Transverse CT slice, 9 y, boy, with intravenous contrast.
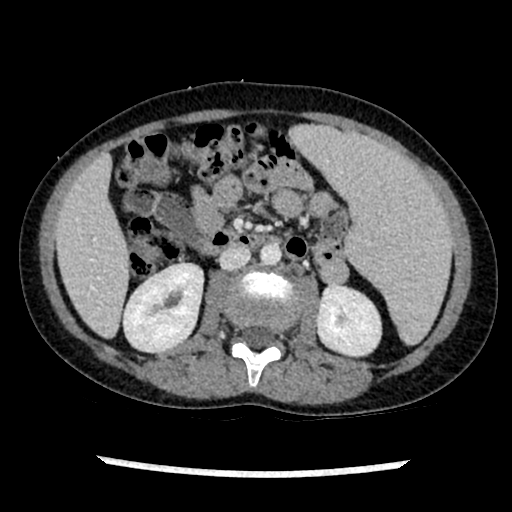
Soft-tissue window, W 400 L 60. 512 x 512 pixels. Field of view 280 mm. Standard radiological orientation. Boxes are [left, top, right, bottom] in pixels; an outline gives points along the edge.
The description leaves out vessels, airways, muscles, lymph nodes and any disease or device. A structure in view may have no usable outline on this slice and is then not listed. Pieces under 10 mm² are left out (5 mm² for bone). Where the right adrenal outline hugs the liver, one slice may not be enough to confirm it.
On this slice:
[{"structure": "spinal canal", "location": ["[242, 326, 273, 348]"]},
{"structure": "liver", "location": ["outline 102,153 107,153 111,159 107,201 123,238 128,262 123,304 116,332 110,339 89,326 74,305 64,283 56,247 56,227 64,201 82,171"], "area": "26.8 cm²"},
{"structure": "spleen", "location": ["outline 298,122 355,132 386,144 411,161 437,193 451,226 453,250 441,303 431,325 418,342 408,344 400,338 386,297 349,260 346,239 354,226 350,206 290,137 288,127"], "area": "53.5 cm²"},
{"structure": "duodenum", "location": ["outline 222,227 242,234 275,234 280,236 283,240 281,242 269,241 255,249 251,249 238,243 232,244 217,255 203,255 201,249 210,234"], "area": "3.6 cm²"},
{"structure": "small intestine", "location": ["outline 271,127 281,128 287,134 315,184 331,192 348,209 349,225 343,248 349,277 341,283 322,282 311,258 295,260 288,257 283,247 287,239 299,234 313,243 318,236 319,224 308,212 294,217 283,216 264,194 244,194 231,210 228,222 213,228 198,248 188,246 177,232 151,215 127,213 122,207 124,194 135,186 185,196 188,186 193,183 209,186 227,174 241,172 263,154"], "area": "36.9 cm²"},
{"structure": "large intestine", "location": ["outline 247,120 257,120 265,127 263,149 243,167 223,173 211,182 201,179 196,173 196,166 183,158 172,159 168,163 171,182 163,188 144,183 124,188 115,178 116,166 124,154 124,143 129,138 163,132 179,142 187,139 193,128 204,122 218,121 228,125 243,124", "outline 136,214 148,216 157,228 164,227 178,235 186,249 181,260 174,263 160,262 154,272 143,279 135,278 130,274 126,226 128,220"], "area": "27.3 cm²"},
{"structure": "right kidney", "location": ["outline 183,262 196,264 203,272 202,294 191,333 184,341 164,351 143,352 135,349 126,339 122,326 128,299 145,280 165,268"], "area": "16.5 cm²"},
{"structure": "left kidney", "location": ["outline 329,284 347,286 361,292 377,310 382,324 382,336 376,348 369,354 362,357 345,355 328,347 320,340 317,332 317,315 322,294"], "area": "11.3 cm²"},
{"structure": "bones", "location": ["outline 235,343 244,344 255,355 260,354 266,349 273,346 280,351 280,356 278,359 268,362 261,370 257,383 255,385 251,385 248,379 248,369 246,363 242,358 235,357 232,354 232,346", "[243, 272, 289, 298]"]},
{"structure": "skin surface", "location": ["outline 220,81 317,86 367,100 414,128 460,177 478,204 491,234 497,266 497,303 485,343 473,361 451,383 415,403 355,417 313,418 256,406 173,409 141,403 102,387 65,362 43,339 24,299 18,250 26,208 44,175 81,137 126,108 165,92"]}]